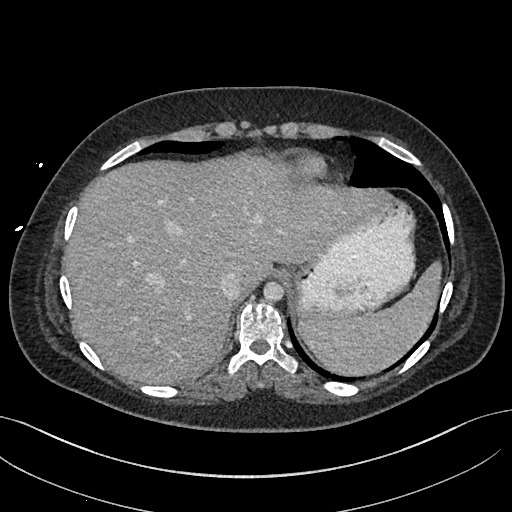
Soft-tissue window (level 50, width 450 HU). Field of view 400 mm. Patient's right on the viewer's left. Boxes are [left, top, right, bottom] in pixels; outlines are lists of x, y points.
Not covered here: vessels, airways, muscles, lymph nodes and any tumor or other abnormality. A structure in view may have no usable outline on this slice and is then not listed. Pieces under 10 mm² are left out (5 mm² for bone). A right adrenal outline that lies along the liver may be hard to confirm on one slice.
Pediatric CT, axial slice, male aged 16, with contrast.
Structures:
Spinal canal: [253, 340, 267, 353]
Right lung: outline 167,141 215,142 218,143 219,146 215,149 203,153 182,153 180,151 144,151 148,147 153,146 159,142
Left lung: outline 296,344 314,364 314,367 310,365 299,353; outline 352,137 371,142 392,156 410,164 429,183 441,205 444,232 434,210 411,189 395,185 358,187 351,183 350,178 356,165 356,154 350,143
Heart: outline 310,154 320,155 325,160 327,170 323,178 314,179 303,176 294,167 293,160 295,158
Esophagus: outline 274,267 279,269 285,269 288,271 292,275 291,279 286,282 275,278 272,274 272,269
Liver: outline 234,153 272,158 299,177 327,186 382,189 392,198 341,231 301,263 291,265 274,261 265,277 234,303 222,351 203,374 184,381 154,383 117,372 88,340 72,300 70,248 78,210 86,191 100,177 130,164 154,160 198,163
Spleen: outline 437,261 441,266 440,279 429,321 415,343 390,365 363,375 339,373 321,363 303,340 297,327 299,319 354,318 385,310 408,294 430,265
Stomach: outline 394,200 407,204 415,217 413,274 406,287 370,313 325,319 300,316 293,297 294,275 300,267 335,237
Skeleton: outline 62,276 64,276 68,281 71,296 70,307 68,307 64,301 60,290 60,279; outline 73,207 77,209 76,219 71,233 66,239 64,233 66,218 68,212; outline 81,342 88,345 94,352 99,359 103,368 102,369 95,365 83,353 80,348; outline 134,142 137,142 139,144 140,148 138,150 117,163 102,169 102,166 113,155; outline 144,386 168,386 173,388 176,392 169,397 154,396 145,393 141,389; outline 252,303 269,305 277,311 280,318 279,325 283,334 279,345 296,362 297,364 293,373 287,371 274,359 268,359 261,364 253,359 247,359 235,371 230,373 228,368 230,361 240,351 241,346 239,339 240,317 246,306 with a hole 257,337 265,338 270,345 270,348 262,355 258,355 249,349 249,345; outline 328,382 339,382 343,384 348,384 357,388 357,391 347,396 338,395 331,392 325,387 325,385; outline 382,138 409,152 417,159 419,163 416,164 413,162 406,161 382,147 379,144; outline 425,342 428,342 429,346 424,354 407,369 400,371 408,358; outline 449,282 452,287 451,295 444,309 440,311 440,301 442,298 442,293 446,284; outline 444,205 449,210 453,224 452,242 448,234 448,228 444,216
Outer skin contour: outline 231,86 309,86 370,96 411,115 451,151 487,211 503,263 505,287 501,319 493,342 476,365 398,407 351,425 297,433 223,433 175,427 119,411 47,379 28,360 18,344 10,317 10,272 22,231 58,169 93,130 139,102 182,90